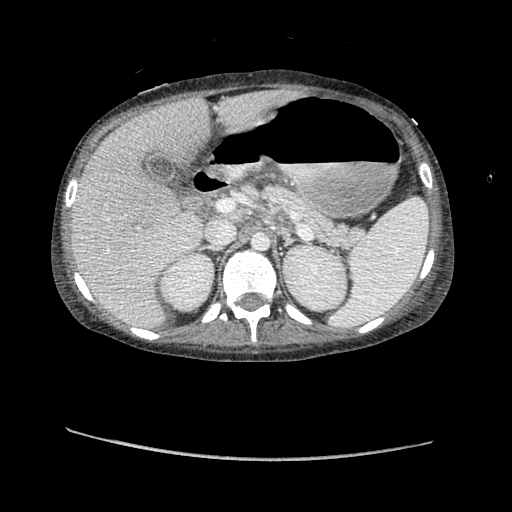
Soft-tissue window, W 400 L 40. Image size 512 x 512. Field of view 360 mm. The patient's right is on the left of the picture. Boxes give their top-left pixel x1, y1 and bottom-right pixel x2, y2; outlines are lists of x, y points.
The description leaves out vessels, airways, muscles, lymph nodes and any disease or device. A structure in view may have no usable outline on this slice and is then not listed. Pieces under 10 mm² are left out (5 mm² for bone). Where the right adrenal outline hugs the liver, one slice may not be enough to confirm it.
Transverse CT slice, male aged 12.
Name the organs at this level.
Liver, gallbladder, right kidney, duodenum, stomach, spinal canal, pancreas, left adrenal gland, left kidney and spleen.
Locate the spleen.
Outline [413, 196, 425, 200, 429, 228, 423, 258, 410, 287, 393, 305, 367, 321, 347, 327, 331, 326, 328, 319, 345, 305, 351, 294, 350, 253, 384, 214].
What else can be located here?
Liver: outline [195, 97, 202, 97, 207, 102, 210, 135, 194, 159, 184, 168, 178, 167, 159, 150, 143, 159, 147, 174, 155, 182, 170, 188, 179, 206, 198, 215, 203, 224, 202, 243, 170, 261, 156, 277, 153, 289, 164, 312, 166, 325, 161, 329, 147, 329, 118, 319, 93, 294, 72, 250, 72, 209, 82, 171, 109, 133, 142, 112]; outline [267, 90, 295, 90, 304, 92, 304, 94, 279, 103, 246, 122, 229, 127, 225, 126, 219, 120, 214, 111, 216, 102, 221, 98]
Gallbladder: x1=145 y1=152 x2=175 y2=184; x1=182 y1=195 x2=203 y2=210
Right kidney: x1=159 y1=253 x2=214 y2=311
Duodenum: x1=187 y1=168 x2=233 y2=197
Stomach: outline [308, 95, 330, 96, 364, 106, 386, 121, 397, 134, 402, 154, 397, 180, 386, 197, 362, 215, 350, 218, 326, 215, 307, 202, 275, 166, 263, 167, 234, 181, 205, 162, 208, 148, 220, 136, 259, 122, 275, 108]
Spinal canal: x1=239 y1=292 x2=261 y2=309
Pancreas: outline [267, 184, 288, 191, 310, 209, 332, 222, 363, 228, 365, 232, 347, 249, 327, 245, 314, 235, 311, 227, 307, 223, 284, 208, 269, 202, 262, 195, 261, 189]
Left adrenal gland: x1=281 y1=230 x2=297 y2=246
Left kidney: outline [297, 245, 324, 248, 334, 253, 342, 261, 346, 271, 347, 290, 343, 301, 336, 308, 323, 312, 313, 311, 296, 301, 289, 292, 284, 281, 282, 263, 287, 251]
Bones: x1=65 y1=180 x2=77 y2=205; outline [76, 274, 78, 274, 85, 282, 91, 295, 91, 299, 88, 299, 78, 288, 74, 277]; outline [133, 327, 146, 329, 157, 334, 158, 336, 154, 339, 140, 337, 131, 330]; x1=202 y1=304 x2=219 y2=322; x1=223 y1=250 x2=275 y2=304; outline [264, 305, 266, 305, 269, 308, 269, 314, 267, 316, 262, 316, 257, 321, 255, 328, 255, 341, 253, 341, 252, 331, 249, 322, 245, 317, 237, 318, 234, 314, 232, 306, 238, 306, 244, 310, 251, 312, 255, 311]; outline [288, 306, 294, 307, 304, 315, 310, 322, 307, 324, 302, 323, 291, 317, 287, 311]; x1=359 y1=317 x2=383 y2=332; x1=420 y1=164 x2=431 y2=187; x1=420 y1=251 x2=433 y2=277
Skin surface: outline [272, 69, 308, 72, 359, 85, 395, 104, 418, 126, 441, 170, 453, 230, 453, 273, 447, 293, 436, 311, 421, 325, 380, 343, 294, 361, 210, 361, 166, 355, 125, 344, 79, 322, 56, 287, 50, 245, 60, 182, 74, 149, 86, 131, 109, 110, 149, 88, 211, 74]